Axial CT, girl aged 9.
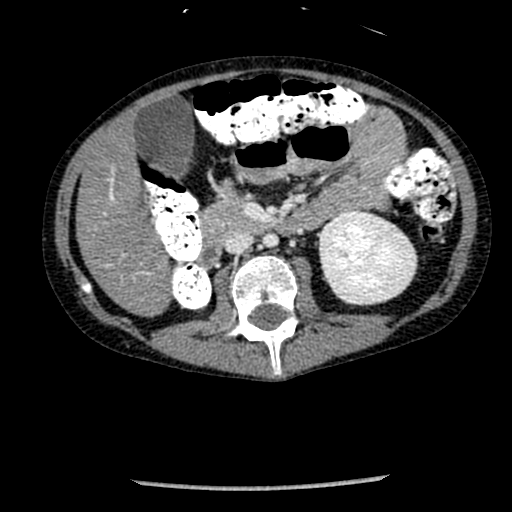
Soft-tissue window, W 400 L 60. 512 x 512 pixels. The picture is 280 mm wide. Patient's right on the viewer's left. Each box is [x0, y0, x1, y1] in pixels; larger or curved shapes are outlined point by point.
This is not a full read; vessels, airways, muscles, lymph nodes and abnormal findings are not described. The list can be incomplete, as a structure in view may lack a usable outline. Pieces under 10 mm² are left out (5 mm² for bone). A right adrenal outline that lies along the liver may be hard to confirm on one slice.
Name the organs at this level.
Spinal canal, liver, gallbladder, pancreas, duodenum, small intestine, large intestine and left kidney.
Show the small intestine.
Outline 374,106 389,108 400,118 410,150 383,176 383,187 390,196 386,208 342,211 308,231 294,212 338,181 347,168 346,164 308,174 291,173 272,183 254,183 241,178 230,163 234,150 243,144 282,138 307,127 352,124.
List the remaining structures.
Spinal canal: outline 263,303 276,304 283,311 283,317 280,324 272,329 263,329 258,327 252,321 252,310
Liver: outline 131,108 129,134 137,161 141,203 161,242 170,272 169,302 163,311 155,315 141,315 122,307 101,287 84,260 77,236 78,194 88,159 106,128
Gallbladder: outline 170,94 182,97 189,104 193,120 194,143 191,162 181,177 170,175 149,163 139,153 132,138 131,124 138,108 153,99
Pancreas: outline 225,179 231,180 234,187 245,199 246,203 243,209 244,215 251,220 265,222 267,224 267,228 263,233 255,235 247,232 237,232 225,239 221,236 210,210 210,206 217,199 222,182
Duodenum: outline 204,207 207,208 213,219 222,246 221,254 218,261 214,266 209,269 202,267 197,260 202,246 202,232 199,212; outline 287,216 295,216 299,222 299,227 294,233 285,235 278,232 274,228 274,224
Large intestine: outline 140,161 180,181 198,202 197,220 201,239 195,262 205,271 210,284 210,298 202,307 185,307 173,294 172,272 175,262 147,214; outline 264,72 274,73 280,78 305,78 346,86 361,96 368,108 349,123 307,124 293,133 279,132 270,139 222,144 197,120 192,106 194,91 212,80 248,77; outline 423,147 432,148 447,161 456,186 457,203 453,214 443,222 441,235 432,241 424,241 420,237 418,227 422,219 416,214 414,206 394,196 384,184 384,178 391,168
Left kidney: outline 351,211 367,212 391,222 408,238 417,255 415,272 406,287 377,303 343,301 331,289 322,269 320,233 330,220
Skeleton: outline 263,256 275,257 286,264 295,278 297,288 291,310 275,302 259,303 246,318 251,324 266,331 276,329 291,317 297,321 293,334 279,345 279,373 274,372 269,348 263,340 249,340 241,333 229,334 239,324 232,295 234,278 247,262
Outer skin contour: outline 241,56 300,56 370,72 420,100 460,136 485,183 491,210 491,244 477,289 449,324 427,337 394,349 284,381 265,382 194,373 124,355 100,345 70,319 50,285 42,254 46,193 64,151 97,116 142,84 193,64